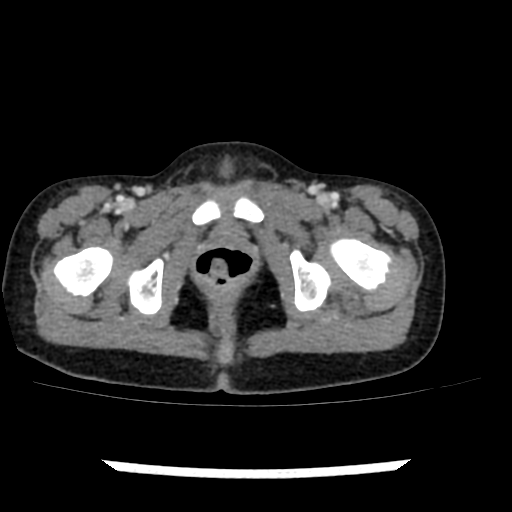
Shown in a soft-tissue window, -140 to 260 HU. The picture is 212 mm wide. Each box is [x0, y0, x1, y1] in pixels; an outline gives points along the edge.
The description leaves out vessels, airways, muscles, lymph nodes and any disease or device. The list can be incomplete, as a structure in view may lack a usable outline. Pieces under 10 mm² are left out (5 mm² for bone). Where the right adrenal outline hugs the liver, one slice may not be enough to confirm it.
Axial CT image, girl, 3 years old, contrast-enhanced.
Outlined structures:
- Right proximal femur: outline 90,247 101,247 107,250 112,257 111,268 106,277 88,295 79,296 72,294 57,281 54,267 63,258
- Rectum: outline 208,242 246,246 255,250 260,258 260,268 253,280 241,291 225,299 205,293 189,276 188,266 192,253 199,246
- Urinary bladder: [210, 221, 248, 235]
- Left proximal femur: outline 341,238 354,238 384,252 391,258 391,262 388,265 388,272 384,276 383,283 378,284 373,289 367,289 344,272 335,261 330,251 330,244
- Other bones: outline 157,259 160,259 163,262 161,305 156,312 152,314 146,314 142,313 131,302 128,281 130,276 135,271 146,268; [192, 201, 220, 224]; [234, 198, 263, 222]; outline 295,250 297,250 307,262 319,264 329,276 330,284 327,288 326,295 321,304 312,310 301,311 294,303 295,287 290,255
- Skin surface: outline 221,141 257,144 318,172 379,180 400,188 422,205 435,225 443,249 445,297 435,341 416,364 390,377 360,384 286,395 243,397 157,391 85,381 37,361 20,347 1,305 4,301 1,258 18,220 32,200 63,180 100,174 146,174 162,168 196,146